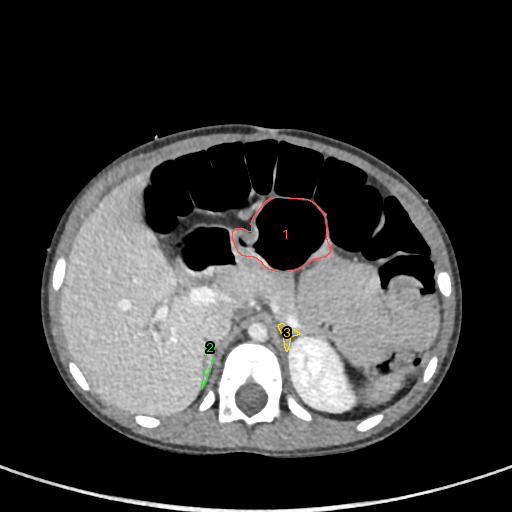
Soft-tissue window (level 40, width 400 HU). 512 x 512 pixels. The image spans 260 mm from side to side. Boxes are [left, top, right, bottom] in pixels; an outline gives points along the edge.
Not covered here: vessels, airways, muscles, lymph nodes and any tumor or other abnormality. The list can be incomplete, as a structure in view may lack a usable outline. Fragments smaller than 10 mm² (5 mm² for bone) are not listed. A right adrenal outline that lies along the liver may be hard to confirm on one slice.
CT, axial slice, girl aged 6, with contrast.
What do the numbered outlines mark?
1: stomach
2: right adrenal gland
3: left adrenal gland
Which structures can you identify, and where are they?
Spinal canal: [235, 383, 265, 412]
Liver: outline 142,172 147,175 140,198 141,217 157,240 164,258 173,265 177,257 189,274 186,296 200,305 228,300 227,294 212,287 216,270 224,268 235,269 247,293 242,305 233,310 228,332 219,339 206,342 202,373 194,398 182,410 167,415 129,411 103,398 76,362 61,317 66,269 78,233 108,194
Spleen: [356, 373, 404, 407]
Stomach: outline 273,197 308,199 320,208 325,216 326,238 330,246 330,252 326,256 315,258 295,270 275,271 265,267 255,257 241,255 237,251 232,231 235,228 250,231 255,213 266,200
Pancreas: outline 242,265 267,272 291,274 294,279 293,302 298,313 296,315 292,313 283,315 280,306 275,301 265,298 258,292 246,289 239,276 239,267; [300, 322, 326, 337]
Duodenum: [178, 223, 239, 276]
Small intestine: outline 331,255 370,266 399,255 430,259 435,265 440,311 439,329 432,344 422,348 393,347 380,359 365,365 352,365 326,329 305,320 298,306 300,275 318,260
Large intestine: outline 264,136 292,140 363,169 376,187 399,198 428,240 432,253 428,256 396,253 376,263 343,253 330,241 324,210 313,199 302,196 256,195 244,207 232,212 193,213 166,237 151,229 143,215 142,202 154,165 193,149; [371, 349, 428, 376]
Right adrenal gland: [201, 342, 214, 388]
Left adrenal gland: [277, 323, 299, 351]
Left kidney: outline 302,336 320,338 335,350 356,396 357,402 354,406 342,412 321,411 308,405 297,394 290,376 288,355 293,341
Bones: [53, 260, 65, 288]; [70, 364, 87, 388]; [137, 416, 158, 427]; [200, 393, 213, 409]; outline 242,344 263,346 277,360 281,390 277,413 269,421 250,423 242,418 231,421 220,419 219,387 224,366 230,353 with a hole 249,376 253,377 268,395 265,407 251,417 243,414 234,400 235,391; [289, 399, 309, 419]; [358, 415, 380, 431]; [424, 359, 436, 379]; [438, 273, 450, 295]
Skin surface: outline 222,125 308,132 357,148 401,175 425,199 442,224 453,249 461,286 461,324 457,345 451,363 430,399 407,423 385,439 352,451 310,457 175,453 138,443 106,425 84,407 60,375 44,334 41,287 48,246 66,208 98,171 122,154 162,136